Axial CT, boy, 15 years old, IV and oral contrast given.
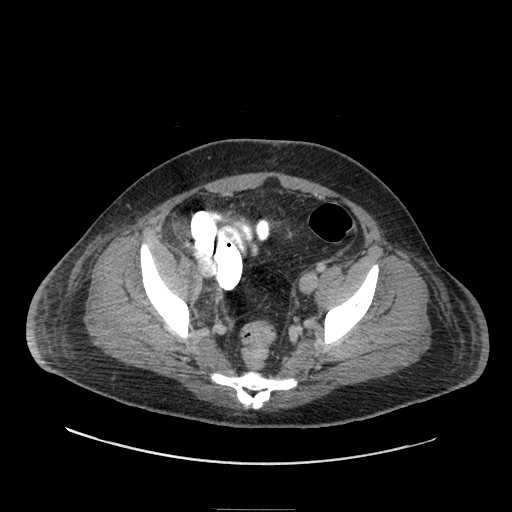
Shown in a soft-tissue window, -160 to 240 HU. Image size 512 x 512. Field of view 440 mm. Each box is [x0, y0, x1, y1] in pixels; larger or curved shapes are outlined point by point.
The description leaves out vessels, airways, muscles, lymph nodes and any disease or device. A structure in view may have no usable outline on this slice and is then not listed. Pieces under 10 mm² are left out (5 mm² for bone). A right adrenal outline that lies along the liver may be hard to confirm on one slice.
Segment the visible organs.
Small intestine at outline 196,210 238,213 251,221 263,219 269,223 268,238 259,245 255,257 247,256 243,259 241,276 232,289 225,290 218,285 215,278 217,268 215,261 208,255 195,252 192,247 190,218; 29.3 cm². Large intestine: [306, 201, 354, 245]; 11.5 cm². Rectum: [240, 321, 276, 370]; 10.1 cm². Bones at outline 143,244 148,247 163,282 172,293 184,301 188,308 188,335 184,338 169,329 165,320 158,313 147,296 143,285 140,259 140,250; outline 217,373 229,378 238,378 249,373 253,373 257,374 261,378 268,380 272,379 279,381 292,379 295,382 295,385 288,389 271,390 269,393 269,397 263,401 259,407 255,408 251,403 246,405 241,402 238,399 237,391 230,385 224,385 214,381 212,379 212,376 with a hole 243,385 254,389 260,389 262,387 267,387 268,389 264,392 258,393 252,398 243,391 241,388; outline 374,265 377,265 378,267 378,275 371,303 362,317 346,333 334,342 327,344 324,339 324,322 327,313 332,308 349,299 359,289. Skin surface at outline 232,138 321,144 349,156 381,180 405,206 437,261 478,302 489,338 487,361 481,374 473,382 454,391 368,419 327,427 249,428 216,425 127,405 42,368 28,348 26,319 32,297 46,275 106,208 144,174 187,150.